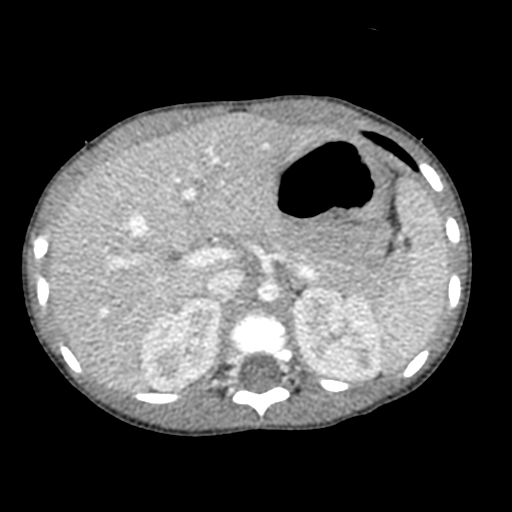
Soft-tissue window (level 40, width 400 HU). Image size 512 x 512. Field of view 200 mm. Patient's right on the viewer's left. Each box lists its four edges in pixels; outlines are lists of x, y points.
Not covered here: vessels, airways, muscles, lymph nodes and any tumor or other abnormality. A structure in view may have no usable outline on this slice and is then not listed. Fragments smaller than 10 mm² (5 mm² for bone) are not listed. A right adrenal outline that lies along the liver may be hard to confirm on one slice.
Axial CT image, male, younger than 2 years, with intravenous and oral contrast.
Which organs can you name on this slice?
Vertebral canal, left lung, liver, spleen, stomach, pancreas, small bowel, large bowel, left adrenal, right kidney and left kidney.
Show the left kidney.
Outline (311, 287) (330, 289) (344, 298) (361, 296) (368, 302) (381, 349) (381, 369) (376, 376) (362, 380) (330, 377) (313, 370) (304, 359) (296, 339) (293, 305) (302, 292).
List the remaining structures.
Vertebral canal: left=241, top=354, right=279, bottom=391
Left lung: outline (368, 133) (382, 136) (396, 144) (410, 157) (413, 161) (414, 166) (410, 165) (391, 151) (374, 141) (367, 135)
Liver: outline (231, 113) (262, 116) (288, 126) (324, 126) (342, 136) (316, 143) (278, 167) (270, 206) (252, 233) (214, 237) (175, 260) (184, 266) (205, 271) (204, 283) (212, 297) (183, 299) (178, 309) (163, 310) (146, 327) (137, 343) (137, 369) (145, 389) (125, 389) (102, 382) (91, 376) (78, 360) (52, 303) (49, 260) (56, 217) (87, 175) (106, 158) (195, 122)
Spleen: outline (402, 177) (419, 185) (432, 202) (445, 241) (447, 275) (443, 307) (433, 331) (398, 371) (386, 375) (386, 344) (378, 316) (403, 282) (413, 249) (402, 229) (395, 205) (396, 185)
Stomach: outline (335, 139) (353, 142) (394, 177) (386, 219) (323, 225) (297, 221) (277, 211) (278, 172) (305, 152)
Pancreas: outline (281, 218) (291, 221) (313, 241) (341, 256) (392, 265) (397, 273) (395, 280) (383, 294) (370, 299) (361, 292) (345, 292) (328, 286) (307, 265) (300, 265) (292, 270) (279, 262) (266, 244) (266, 234) (270, 225)
Small bowel: outline (373, 222) (386, 222) (391, 228) (391, 233) (383, 231) (375, 237) (373, 241) (373, 250) (376, 256) (374, 258) (354, 257) (339, 251) (318, 240) (302, 227) (302, 224) (308, 224) (323, 229) (329, 229)
Large bowel: left=376, top=235, right=402, bottom=260
Left adrenal: left=280, top=272, right=302, bottom=289
Right kidney: outline (198, 298) (216, 300) (219, 304) (216, 333) (220, 343) (215, 346) (218, 353) (208, 369) (196, 380) (178, 389) (161, 391) (142, 375) (141, 338) (162, 314) (177, 314) (186, 300)
Bone: left=34, top=237, right=47, bottom=258; left=37, top=277, right=48, bottom=305; left=61, top=346, right=81, bottom=372; left=136, top=393, right=177, bottom=403; left=232, top=315, right=291, bottom=360; outline (275, 387) (281, 387) (285, 389) (289, 395) (283, 400) (276, 401) (270, 404) (262, 414) (260, 414) (255, 408) (249, 404) (237, 403) (233, 400) (234, 395) (240, 390) (261, 394); left=321, top=379, right=347, bottom=391; left=403, top=351, right=427, bottom=376; left=420, top=164, right=442, bottom=191; left=446, top=218, right=459, bottom=242; left=448, top=275, right=460, bottom=307
Body surface (skin): outline (294, 94) (334, 97) (373, 112) (425, 147) (448, 173) (463, 206) (472, 249) (470, 294) (463, 323) (453, 345) (430, 376) (411, 392) (363, 415) (321, 428) (183, 436) (143, 429) (107, 413) (78, 391) (54, 365) (40, 344) (26, 309) (21, 280) (22, 248) (30, 218) (44, 188) (80, 148) (132, 115) (187, 102)